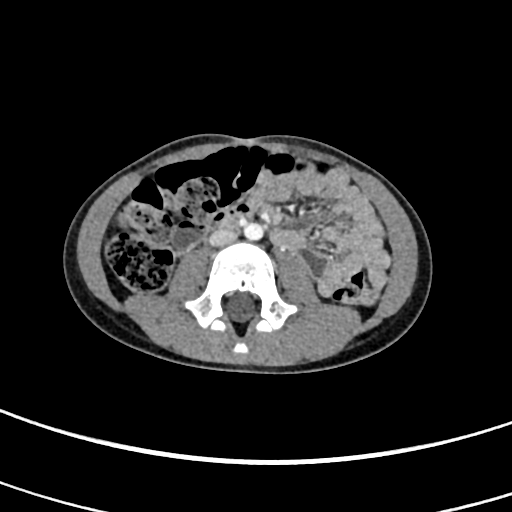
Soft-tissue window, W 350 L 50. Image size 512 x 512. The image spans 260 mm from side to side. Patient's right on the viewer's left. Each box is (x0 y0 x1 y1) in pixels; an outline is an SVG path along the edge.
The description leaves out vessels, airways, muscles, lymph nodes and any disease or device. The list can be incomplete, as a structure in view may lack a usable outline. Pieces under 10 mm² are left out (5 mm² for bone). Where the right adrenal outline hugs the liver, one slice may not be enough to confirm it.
Axial CT, female, 5 years old, with contrast.
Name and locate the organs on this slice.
Large bowel at outline M240 144L290 153L306 160L308 166L273 175L269 169L248 157L241 163L233 180L241 193L237 201L219 209L208 223L182 219L173 226L169 242L175 252V265L167 285L155 293H139L126 287L114 274L104 255L108 225L123 199L142 178L160 166L200 158Z; outline M364 269L367 273L369 284L378 293L377 303L373 306H370L347 304L334 301L332 299V293L336 289L344 285L350 276Z. Small bowel: outline M249 158L274 177L307 170L310 162L321 173L332 166L343 168L379 216L390 255L385 285L380 289L374 287L368 270L363 267L353 271L329 297H323L317 280L307 271L300 257L270 238L269 229L272 227L300 230L307 234V241L328 259L337 257L341 248L323 241L321 233L326 226L345 233L351 228L353 217L348 211L335 215L332 208L338 200L331 196L294 191L290 200L263 203L252 221L241 216L235 229L212 231L204 245L191 249L174 248L171 235L179 222L208 225L219 211L242 198L243 193L234 182L242 164Z. The bone is at outline M232 244L253 246L269 258L277 294L283 302L296 308L278 328L263 331L256 327L264 319L261 316L262 301L256 293L248 289L242 291L236 288L222 294V314L215 318L223 323L222 330L213 329L210 323L203 327L194 313L186 307V302H191L203 294L216 256Z; (234 344 247 352). Body surface (skin) at outline M198 134L220 135L243 142L269 136L316 140L353 156L392 183L419 217L431 252L429 291L409 329L381 351L347 365L306 373L270 374L204 369L167 361L125 345L95 326L74 301L64 274V243L74 216L93 191L116 172L172 141Z.